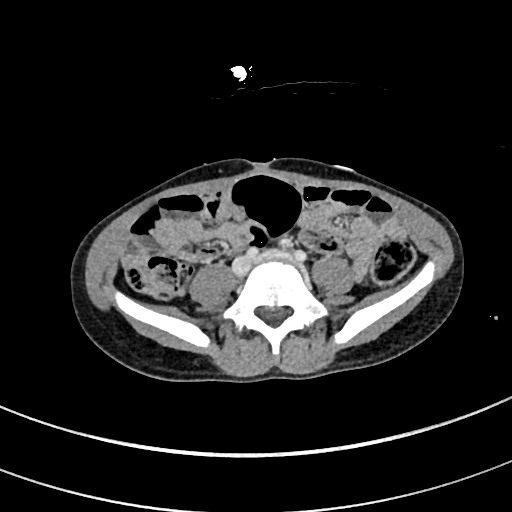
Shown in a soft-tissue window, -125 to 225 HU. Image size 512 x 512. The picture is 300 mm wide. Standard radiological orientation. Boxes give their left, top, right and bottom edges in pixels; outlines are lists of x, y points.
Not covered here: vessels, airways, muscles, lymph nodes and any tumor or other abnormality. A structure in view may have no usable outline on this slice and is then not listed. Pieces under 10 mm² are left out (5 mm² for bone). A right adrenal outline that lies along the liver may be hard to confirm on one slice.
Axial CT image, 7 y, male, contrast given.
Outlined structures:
[{"structure": "small intestine", "location": ["outline (224, 188) (243, 217) (243, 250) (237, 252) (225, 239) (216, 237) (194, 242) (192, 249) (194, 252) (198, 248) (217, 248) (220, 252) (217, 257) (205, 256) (190, 262) (153, 251) (122, 266) (121, 251) (126, 234) (137, 216) (153, 201) (169, 195) (211, 193)", "outline (289, 180) (368, 190) (393, 207) (405, 229) (405, 236) (385, 235) (379, 240) (371, 253) (365, 275) (356, 282) (353, 262) (342, 237) (298, 225) (305, 209) (304, 197) (300, 189)"]},
{"structure": "large intestine", "location": ["left=125, top=256, right=194, bottom=299", "outline (258, 173) (289, 182) (298, 189) (303, 200) (301, 214) (295, 225) (264, 248) (250, 247) (245, 243) (243, 226) (248, 219) (230, 197) (230, 188) (234, 182)", "left=298, top=229, right=344, bottom=254", "left=370, top=238, right=415, bottom=284"]},
{"structure": "bones", "location": ["outline (117, 294) (121, 294) (149, 310) (194, 325) (207, 337) (207, 344) (196, 345) (168, 331) (137, 319) (119, 306) (116, 300)", "outline (269, 262) (292, 266) (308, 291) (325, 309) (323, 315) (298, 329) (290, 330) (280, 340) (276, 353) (272, 350) (269, 340) (260, 331) (239, 326) (224, 314) (240, 296) (250, 273) (257, 266) with a hole (274, 303) (289, 305) (294, 310) (293, 314) (277, 328) (266, 325) (253, 313) (258, 305)", "outline (428, 263) (433, 265) (433, 273) (431, 280) (427, 284) (348, 340) (341, 343) (336, 340) (336, 335) (356, 312) (384, 300) (404, 288)"]},
{"structure": "skin surface", "location": ["outline (278, 158) (306, 158) (349, 168) (428, 204) (446, 217) (461, 243) (463, 277) (457, 301) (442, 324) (419, 344) (392, 359) (369, 367) (306, 379) (168, 381) (138, 373) (100, 349) (78, 321) (70, 287) (72, 261) (88, 232) (127, 202) (196, 166) (228, 159) (265, 162)"]}]